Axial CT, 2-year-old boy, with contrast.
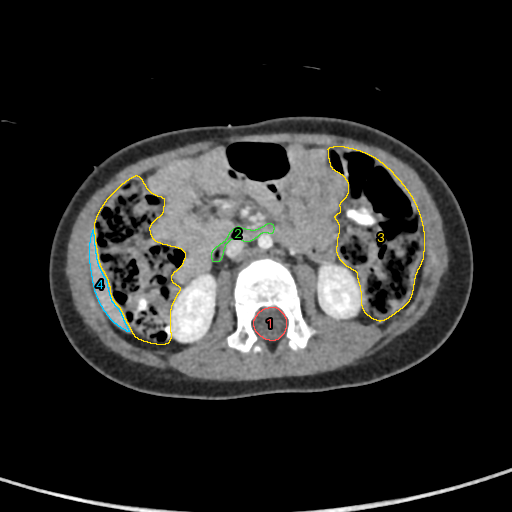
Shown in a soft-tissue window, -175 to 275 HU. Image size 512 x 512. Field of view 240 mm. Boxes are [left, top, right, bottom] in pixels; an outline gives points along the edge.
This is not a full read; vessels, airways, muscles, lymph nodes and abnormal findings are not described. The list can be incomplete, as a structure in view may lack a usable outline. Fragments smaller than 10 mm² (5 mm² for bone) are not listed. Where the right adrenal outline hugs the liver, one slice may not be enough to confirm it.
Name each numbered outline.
1: spinal canal
2: duodenum
3: large intestine
4: liver
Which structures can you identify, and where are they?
Spinal canal: [253, 307, 286, 340]
Liver: outline 93,229 95,252 98,265 106,279 111,300 121,312 129,331 126,331 121,328 109,318 100,305 94,291 89,263 89,242; about 2.5 cm² on this slice
Duodenum: outline 267,223 273,224 274,229 272,233 263,232 250,241 231,239 225,245 221,259 219,261 212,261 212,250 225,240 229,232 233,228 239,226 242,228 254,230; about 1.6 cm² on this slice
Small intestine: outline 234,140 300,144 308,149 325,150 329,167 345,180 347,186 338,203 339,210 333,215 338,227 335,261 316,261 276,243 273,219 253,199 238,194 208,195 195,201 193,212 201,218 229,218 235,225 210,250 208,271 192,278 184,286 173,278 184,265 187,252 183,247 161,241 152,234 151,227 164,213 167,200 148,187 147,178 170,159 201,154 213,146; about 36.3 cm² on this slice
Large intestine: outline 135,175 152,193 164,198 163,212 149,228 152,237 185,252 182,265 171,276 180,290 171,306 171,338 165,344 150,343 134,336 112,299 108,280 98,260 94,233 96,216 106,199; outline 333,146 360,150 382,162 408,190 421,217 424,251 411,297 402,308 384,320 373,319 364,312 357,273 346,266 336,252 339,225 334,216 340,211 339,204 348,192 348,183 330,166 327,149; about 45.6 cm² on this slice
Right kidney: [171, 274, 216, 343]; about 5.3 cm² on this slice
Left kidney: [317, 264, 359, 319]; about 4.4 cm² on this slice
Skeleton: outline 269,259 281,264 289,272 295,284 301,317 312,333 304,347 293,349 289,345 288,318 283,310 274,304 262,305 255,311 250,322 256,340 249,350 244,352 231,347 227,340 238,328 234,296 236,282 243,270 251,263
Outer skin contour: outline 288,116 339,118 384,132 424,158 445,181 461,209 473,256 471,289 455,328 430,355 400,373 364,385 327,391 275,392 235,399 186,399 137,391 97,371 70,343 50,291 52,242 58,223 80,185 109,156 151,136 198,126 238,127